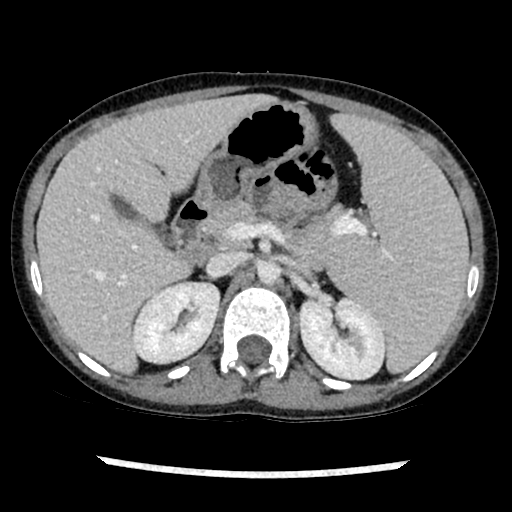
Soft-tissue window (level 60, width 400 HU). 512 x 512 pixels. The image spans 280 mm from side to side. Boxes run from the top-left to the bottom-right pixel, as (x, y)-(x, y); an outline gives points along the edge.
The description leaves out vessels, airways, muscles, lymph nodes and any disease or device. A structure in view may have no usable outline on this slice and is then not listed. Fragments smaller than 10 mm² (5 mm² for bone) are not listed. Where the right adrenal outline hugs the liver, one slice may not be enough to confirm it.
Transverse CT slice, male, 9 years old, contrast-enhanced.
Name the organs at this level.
Spinal canal, liver, gallbladder, spleen, stomach, pancreas, duodenum, small intestine, right kidney and left kidney.
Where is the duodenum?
Outline (191, 196) (211, 212) (198, 228) (198, 237) (201, 244) (209, 248) (211, 251) (210, 257) (199, 267) (193, 266) (186, 258) (175, 250) (178, 236) (172, 227) (174, 216) (181, 205); 5.3 cm².
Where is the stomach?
Outline (278, 101) (297, 104) (313, 115) (318, 131) (316, 140) (307, 149) (280, 159) (252, 175) (234, 202) (214, 209) (203, 205) (196, 197) (198, 180) (210, 157) (222, 145) (226, 133) (249, 113); 20.5 cm².
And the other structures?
- Spinal canal: outline (249, 335) (262, 336) (270, 343) (272, 348) (268, 357) (257, 364) (250, 364) (244, 361) (238, 353) (236, 347) (237, 343) (242, 338)
- Liver: outline (250, 94) (270, 95) (275, 99) (256, 107) (227, 129) (189, 187) (172, 198) (162, 218) (152, 220) (123, 195) (107, 192) (107, 205) (120, 222) (145, 231) (165, 249) (187, 261) (191, 272) (158, 289) (137, 310) (130, 331) (136, 368) (125, 373) (104, 365) (69, 337) (56, 319) (44, 290) (36, 232) (52, 177) (75, 146) (120, 120) (160, 108); 88.6 cm²
- Gallbladder: outline (111, 193) (121, 196) (127, 200) (148, 221) (154, 223) (162, 223) (169, 227) (176, 236) (175, 245) (169, 248) (140, 225) (121, 220) (110, 207) (109, 195); 3.6 cm²
- Spleen: outline (344, 113) (385, 124) (416, 143) (444, 175) (465, 223) (467, 275) (455, 316) (441, 340) (425, 358) (398, 372) (387, 369) (387, 343) (380, 322) (339, 288) (326, 272) (328, 254) (339, 239) (353, 234) (371, 239) (379, 237) (363, 200) (364, 175) (357, 154) (331, 120) (332, 115); 67.0 cm²
- Pancreas: outline (241, 201) (247, 202) (251, 205) (257, 216) (258, 222) (252, 224) (245, 221) (236, 221) (225, 228) (223, 235) (232, 241) (243, 241) (247, 245) (246, 249) (242, 251) (225, 251) (210, 247) (203, 243) (200, 238) (200, 228) (209, 217) (214, 212); outline (336, 202) (341, 204) (342, 210) (332, 225) (333, 242) (327, 251) (322, 269) (316, 271) (293, 254) (283, 232) (271, 222) (286, 222) (297, 232) (304, 232) (313, 227); 10.9 cm²
- Small intestine: outline (314, 145) (324, 147) (336, 166) (339, 183) (336, 197) (319, 219) (304, 230) (299, 230) (286, 220) (262, 220) (253, 204) (243, 196) (250, 179); 16.1 cm²
- Right kidney: outline (186, 281) (210, 283) (219, 291) (219, 307) (207, 339) (195, 352) (178, 361) (156, 364) (142, 359) (133, 345) (132, 330) (136, 316) (154, 294); 16.6 cm²
- Left kidney: outline (341, 297) (349, 298) (361, 306) (372, 316) (383, 333) (383, 362) (378, 371) (366, 379) (350, 380) (327, 373) (313, 360) (302, 342) (299, 314) (308, 299) (328, 308) (338, 337) (348, 335) (334, 312) (334, 304); 15.9 cm²
- Bones: (30, 262)-(42, 294); (79, 353)-(109, 375); (168, 366)-(189, 378); outline (249, 288) (260, 288) (274, 293) (283, 302) (287, 312) (289, 319) (288, 359) (285, 370) (279, 377) (276, 377) (275, 368) (270, 370) (273, 366) (269, 362) (272, 345) (265, 337) (257, 333) (241, 337) (236, 343) (238, 356) (234, 364) (227, 365) (225, 372) (221, 368) (227, 310) (234, 298); (237, 366)-(245, 375); (323, 378)-(350, 389); outline (433, 352) (435, 352) (435, 357) (432, 362) (421, 373) (411, 379) (404, 379) (415, 367); (467, 266)-(478, 296)
- Skin surface: outline (193, 72) (302, 74) (365, 86) (421, 111) (462, 152) (478, 177) (493, 214) (498, 246) (497, 285) (489, 317) (478, 341) (469, 354) (426, 393) (388, 413) (333, 421) (277, 421) (247, 415) (200, 419) (156, 415) (97, 394) (63, 367) (40, 342) (20, 305) (10, 255) (12, 209) (27, 165) (57, 130) (101, 100) (140, 84)